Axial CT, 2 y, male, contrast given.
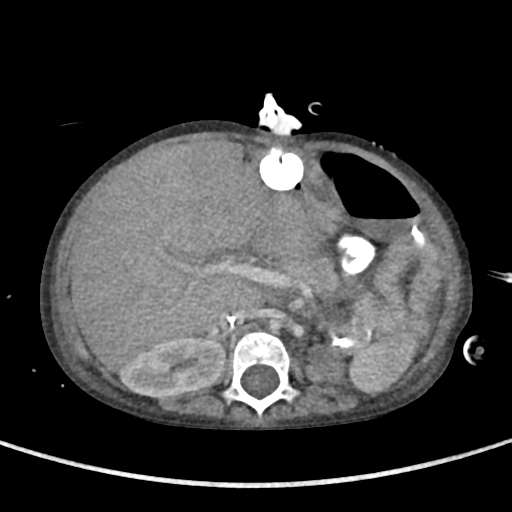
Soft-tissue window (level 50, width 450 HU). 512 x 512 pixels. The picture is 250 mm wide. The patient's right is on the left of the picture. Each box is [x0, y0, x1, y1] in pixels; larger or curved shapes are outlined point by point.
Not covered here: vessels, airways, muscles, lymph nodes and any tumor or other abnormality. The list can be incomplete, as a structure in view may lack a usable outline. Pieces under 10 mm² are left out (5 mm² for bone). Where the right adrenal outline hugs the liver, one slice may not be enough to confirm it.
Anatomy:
- Spinal canal: [242, 365, 278, 396]
- Liver: outline 204,140 263,147 256,165 259,181 270,191 294,196 325,241 306,256 277,257 230,249 218,251 196,264 188,263 165,249 157,249 154,253 158,258 191,278 243,278 267,288 271,296 259,307 223,313 202,334 173,337 156,343 133,356 115,373 89,347 73,305 70,263 78,224 101,187 134,160 161,148
- Spleen: outline 406,332 417,333 419,347 415,357 400,377 382,392 366,393 357,388 349,373 354,353 384,336
- Stomach: outline 311,172 319,175 324,181 324,183 313,190 314,196 317,199 325,200 331,203 341,212 342,228 341,231 334,236 328,236 320,229 295,191 296,186 307,174
- Pancreas: [281, 257, 339, 293]
- Small intestine: outline 417,224 434,239 442,265 442,281 433,303 427,339 424,341 416,330 386,333 345,358 326,334 317,329 317,325 322,321 347,322 351,318 352,307 372,281 387,245 402,238; [336, 234, 375, 275]
- Large intestine: [304, 344, 344, 385]; outline 324,149 355,152 395,174 408,186 419,203 421,218 389,242 380,241 357,229 318,167 317,156
- Right kidney: outline 183,338 208,339 222,346 225,351 225,365 215,382 200,389 157,397 137,393 122,382 120,373 134,358 159,344
- Bones: outline 258,332 273,336 282,344 289,360 286,373 287,385 295,392 290,399 281,397 275,400 260,414 244,401 227,397 225,394 232,386 235,349 246,335 with a hole 254,363 264,363 273,366 280,379 278,387 261,400 247,394 239,383 239,378 243,371
- Skin surface: outline 194,120 227,120 285,136 301,136 312,130 355,136 394,154 441,195 453,211 467,245 473,294 469,315 446,367 422,395 400,409 353,423 299,429 200,429 155,423 117,411 89,395 62,370 42,328 40,278 52,231 64,207 82,183 123,148 153,132